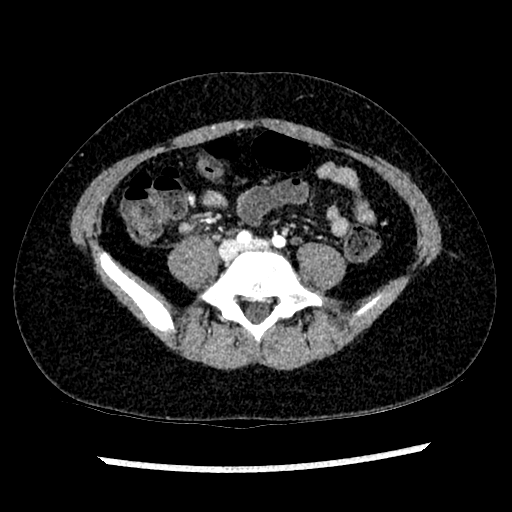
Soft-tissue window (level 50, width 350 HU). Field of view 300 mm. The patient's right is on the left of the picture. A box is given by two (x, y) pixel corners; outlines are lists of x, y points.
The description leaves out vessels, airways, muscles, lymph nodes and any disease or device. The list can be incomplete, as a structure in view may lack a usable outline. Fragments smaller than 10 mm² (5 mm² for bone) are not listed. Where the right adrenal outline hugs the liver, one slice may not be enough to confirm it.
CT, axial slice, female aged 9, contrast-enhanced.
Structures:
- Small intestine: (199, 189)-(228, 209); outline (292, 177) (301, 177) (307, 181) (309, 189) (308, 198) (305, 203) (288, 202) (281, 206) (273, 207) (262, 216) (261, 222) (257, 227) (247, 223) (237, 215) (236, 201) (242, 193) (257, 185) (268, 186) (280, 180); outline (326, 161) (331, 161) (338, 166) (349, 166) (355, 171) (360, 183) (361, 190) (370, 203) (377, 219) (376, 226) (373, 227) (367, 225) (355, 218) (354, 195) (347, 187) (329, 179) (318, 178) (314, 170); (326, 205)-(349, 237)
- Large intestine: outline (171, 164) (175, 165) (180, 172) (180, 181) (187, 200) (187, 214) (180, 220) (168, 221) (158, 237) (147, 245) (139, 245) (126, 231) (120, 212) (119, 206) (124, 190) (136, 172) (141, 171) (156, 176) (164, 166); (196, 135)-(241, 181); (249, 129)-(312, 173); (343, 222)-(382, 263)
- Skeleton: outline (104, 253) (124, 274) (153, 296) (165, 308) (171, 319) (173, 326) (172, 328) (161, 330) (148, 321) (134, 300) (105, 272) (100, 261) (100, 256); outline (246, 251) (266, 251) (281, 256) (289, 264) (299, 284) (318, 296) (321, 304) (306, 305) (290, 316) (280, 316) (259, 340) (238, 321) (225, 318) (217, 306) (202, 296) (220, 279) (233, 261) with a hole (235, 294) (254, 299) (276, 295) (280, 302) (260, 324) (254, 325) (235, 303) (232, 298); outline (378, 296) (379, 297) (375, 303) (362, 313) (358, 314) (359, 310)
- Outer skin contour: outline (215, 72) (292, 72) (323, 78) (354, 90) (400, 122) (457, 186) (473, 211) (489, 247) (496, 299) (491, 326) (481, 349) (449, 386) (393, 409) (338, 419) (298, 423) (170, 423) (84, 405) (61, 392) (37, 366) (18, 327) (13, 285) (20, 245) (40, 198) (68, 160) (122, 108) (175, 80)